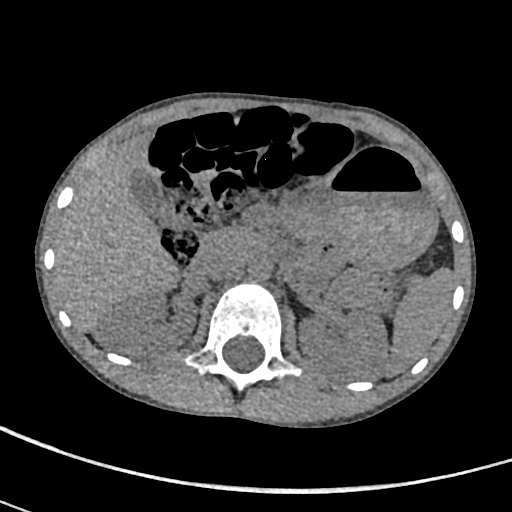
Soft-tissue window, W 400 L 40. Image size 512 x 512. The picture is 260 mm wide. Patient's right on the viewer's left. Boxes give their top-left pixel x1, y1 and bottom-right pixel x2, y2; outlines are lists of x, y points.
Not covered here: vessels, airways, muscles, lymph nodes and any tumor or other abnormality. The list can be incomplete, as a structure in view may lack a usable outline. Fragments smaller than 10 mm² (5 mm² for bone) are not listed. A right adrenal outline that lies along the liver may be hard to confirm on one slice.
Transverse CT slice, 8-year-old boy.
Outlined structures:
The liver is at outline [148, 131, 142, 162, 128, 170, 126, 188, 133, 205, 147, 220, 175, 266, 178, 283, 168, 292, 141, 288, 122, 295, 101, 312, 86, 333, 70, 317, 60, 292, 57, 250, 62, 227, 76, 192, 94, 167, 123, 141]. Right kidney at outline [137, 292, 159, 294, 177, 307, 197, 306, 195, 326, 183, 344, 155, 357, 137, 358, 109, 351, 94, 339, 92, 332, 103, 314, 122, 298]. Small intestine at outline [268, 104, 281, 105, 290, 112, 294, 138, 292, 141, 267, 143, 255, 159, 254, 174, 263, 190, 283, 190, 279, 197, 278, 217, 288, 238, 238, 220, 238, 215, 258, 198, 238, 170, 224, 168, 204, 175, 178, 163, 156, 172, 144, 160, 152, 133, 160, 123, 207, 112]; outline [350, 265, 363, 272, 374, 274, 397, 272, 404, 276, 405, 283, 389, 318, 366, 309, 339, 309, 323, 299, 326, 290]. The large intestine is at outline [177, 165, 198, 176, 234, 170, 241, 175, 255, 197, 250, 204, 207, 231, 184, 269, 180, 269, 166, 251, 151, 221, 162, 211, 165, 201, 159, 175, 163, 170]; outline [295, 111, 346, 124, 355, 132, 355, 146, 333, 168, 315, 179, 291, 186, 264, 189, 258, 182, 256, 162, 268, 144, 295, 142, 295, 127, 291, 120, 291, 114]. Duodenum: outline [225, 225, 250, 228, 301, 246, 324, 244, 337, 252, 345, 265, 322, 292, 307, 298, 295, 292, 286, 282, 278, 264, 268, 259, 257, 259, 235, 267, 217, 281, 191, 272, 189, 268, 208, 232]. Spinal canal: x1=223 y1=335 x2=264 y2=372. Stomach: outline [369, 145, 396, 148, 412, 158, 425, 175, 437, 207, 439, 221, 433, 242, 418, 259, 397, 271, 366, 271, 327, 243, 296, 242, 287, 235, 281, 222, 283, 196, 317, 186, 353, 153]. Left kidney: outline [354, 310, 378, 315, 385, 327, 388, 357, 384, 375, 379, 379, 356, 382, 332, 379, 316, 369, 300, 347, 298, 325, 301, 320, 316, 314, 340, 322]. The spleen is at outline [443, 266, 452, 274, 453, 290, 437, 336, 411, 366, 397, 375, 387, 377, 394, 312, 405, 296, 408, 280, 415, 275, 429, 276]. The bones are at x1=44 y1=251 x2=53 y2=267; x1=58 y1=188 x2=71 y2=207; x1=60 y1=313 x2=69 y2=325; x1=109 y1=354 x2=128 y2=364; outline [242, 284, 259, 286, 271, 295, 279, 315, 281, 356, 299, 370, 298, 374, 276, 375, 239, 387, 226, 375, 201, 372, 187, 362, 190, 354, 207, 344, 210, 324, 221, 298, 230, 289] with a hole [238, 333, 254, 335, 265, 350, 262, 363, 247, 374, 232, 370, 221, 353, 223, 344]; x1=350 y1=382 x2=370 y2=390; x1=413 y1=360 x2=426 y2=372; x1=452 y1=223 x2=463 y2=240; x1=454 y1=288 x2=463 y2=307. Skin surface at outline [201, 92, 239, 93, 269, 99, 309, 99, 372, 108, 409, 128, 443, 167, 469, 221, 475, 250, 475, 290, 467, 321, 453, 349, 438, 370, 410, 395, 369, 418, 332, 427, 282, 427, 230, 417, 178, 413, 147, 405, 110, 388, 86, 370, 59, 340, 42, 305, 34, 262, 38, 227, 52, 188, 81, 149, 128, 114, 159, 100].